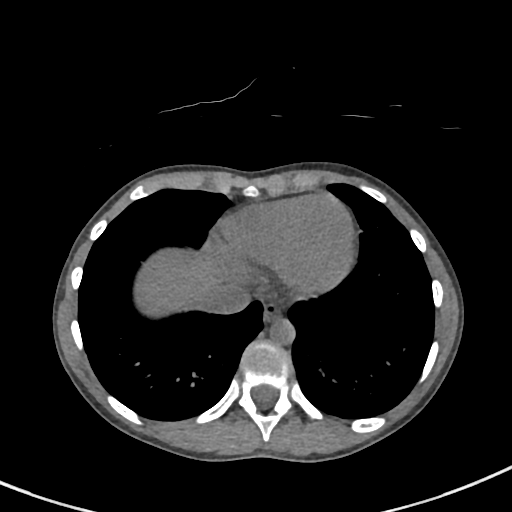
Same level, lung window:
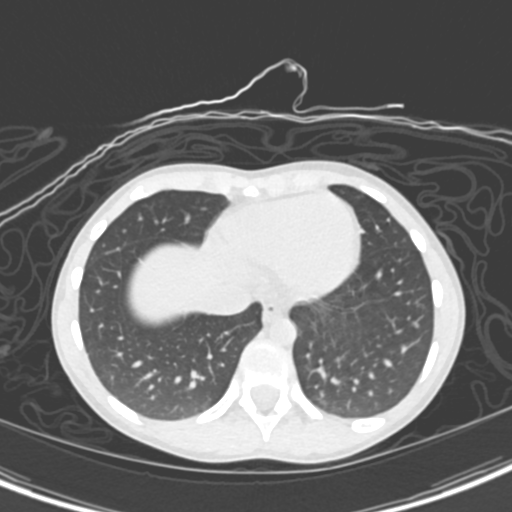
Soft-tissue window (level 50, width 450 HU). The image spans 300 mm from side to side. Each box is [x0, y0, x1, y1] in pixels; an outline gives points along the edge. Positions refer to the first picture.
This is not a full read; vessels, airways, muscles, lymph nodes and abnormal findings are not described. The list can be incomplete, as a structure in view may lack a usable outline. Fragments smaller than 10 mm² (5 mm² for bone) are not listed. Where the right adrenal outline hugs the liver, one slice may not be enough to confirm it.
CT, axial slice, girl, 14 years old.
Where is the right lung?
Outline 161,190 200,190 222,194 230,203 205,232 199,246 185,243 160,245 139,261 129,286 129,301 135,313 142,320 161,322 189,312 229,316 241,312 253,302 258,302 262,308 262,327 243,348 225,392 210,407 180,419 146,417 115,397 102,384 90,364 78,322 78,291 84,265 94,243 131,204.
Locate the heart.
Outline 311,189 332,193 350,213 357,244 353,265 335,286 320,294 286,303 263,299 245,288 229,272 212,250 208,237 225,214 243,203.
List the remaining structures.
Liver: outline 165,248 194,250 211,257 249,294 249,303 232,313 187,308 153,318 141,312 135,304 133,293 137,274 150,256
Spinal canal: [253, 385, 278, 409]
Esophagus: [263, 304, 283, 322]
Left lung: outline 331,184 352,186 382,204 407,231 421,253 431,279 433,336 421,372 409,392 396,405 368,417 341,417 317,407 304,394 292,358 296,326 288,311 299,302 317,300 337,288 354,271 360,256 360,235 364,231 353,209 329,189
Bones: [72, 268, 81, 287]; [72, 322, 81, 346]; [90, 221, 105, 239]; outline 111,397 131,410 137,417 138,422 133,422 116,411 109,402 109,398; [131, 187, 144, 199]; outline 233,382 236,382 238,386 237,397 218,417 209,421 200,422 198,420 199,417 207,410 212,408 226,394; outline 249,371 256,374 270,374 276,376 281,375 284,371 285,383 288,390 290,391 296,385 303,396 319,412 320,417 316,418 311,416 289,392 289,408 279,418 271,429 269,436 265,439 260,427 240,403 243,391 242,385 246,379 246,373 with a hole 259,383 269,383 280,390 280,397 275,406 275,415 261,416 255,411 255,407 249,395 249,390 252,386; [244, 186, 256, 195]; [352, 418, 383, 431]; [364, 188, 385, 201]; [411, 230, 425, 250]; [423, 344, 437, 376]; [432, 281, 442, 305]
Skin surface: outline 299,162 342,164 380,180 411,206 443,249 461,291 463,326 453,361 435,393 410,420 386,437 359,451 326,461 300,462 265,457 229,461 192,459 145,443 112,425 74,385 60,360 54,340 52,313 56,288 81,231 122,187 157,168 206,164 261,170